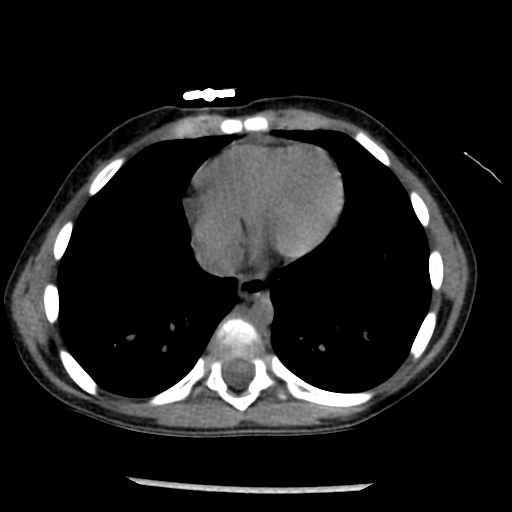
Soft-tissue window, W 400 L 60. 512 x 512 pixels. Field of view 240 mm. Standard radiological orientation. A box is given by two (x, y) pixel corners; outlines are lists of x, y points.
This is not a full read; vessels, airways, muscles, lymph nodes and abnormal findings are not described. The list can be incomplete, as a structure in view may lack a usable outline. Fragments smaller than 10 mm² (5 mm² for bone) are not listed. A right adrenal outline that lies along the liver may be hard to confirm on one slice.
Axial CT image, girl aged 4.
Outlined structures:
| Label | Position |
|---|---|
| Right lung | outline (210, 136) (228, 136) (231, 139) (211, 152) (192, 173) (181, 194) (181, 207) (195, 263) (207, 274) (235, 279) (235, 301) (218, 321) (193, 366) (178, 381) (158, 393) (142, 397) (115, 393) (94, 379) (70, 352) (64, 340) (58, 292) (60, 263) (78, 217) (125, 164) (145, 148) (159, 142) |
| Heart | outline (239, 143) (280, 146) (304, 143) (325, 149) (340, 175) (343, 207) (329, 232) (297, 259) (258, 272) (221, 276) (203, 268) (196, 259) (185, 197) (197, 172) (218, 152) |
| Spinal canal | (222, 358)-(255, 389) |
| Esophagus | (238, 275)-(268, 299) |
| Left lung | outline (295, 130) (340, 132) (365, 149) (402, 186) (427, 241) (427, 272) (431, 287) (427, 311) (399, 366) (381, 382) (361, 391) (331, 391) (305, 381) (281, 361) (272, 345) (274, 304) (270, 291) (273, 282) (279, 279) (276, 273) (308, 255) (332, 236) (346, 201) (342, 173) (334, 157) (320, 145) (284, 135) |
| Skeleton | (44, 285)-(58, 321); (54, 223)-(71, 258); outline (62, 352) (65, 352) (71, 356) (93, 381) (95, 385) (93, 393) (82, 388) (71, 377) (62, 361); (90, 160)-(121, 193); outline (200, 359) (203, 361) (203, 373) (191, 385) (189, 391) (185, 396) (180, 399) (162, 404) (153, 403) (153, 400) (158, 395) (183, 379) (194, 368); outline (254, 360) (260, 360) (263, 362) (265, 366) (265, 373) (272, 382) (268, 386) (261, 389) (255, 398) (243, 410) (238, 409) (224, 399) (217, 390) (212, 389) (208, 386) (207, 382) (212, 370) (211, 367) (214, 363) (218, 363) (220, 365) (221, 378) (226, 386) (226, 393) (235, 398) (248, 395) (250, 393) (249, 385) (255, 377) (256, 370); (220, 319)-(255, 342); (221, 120)-(241, 132); (244, 117)-(267, 129); outline (274, 357) (291, 373) (315, 388) (340, 394) (368, 394) (369, 397) (361, 403) (350, 406) (328, 406) (297, 397) (290, 391) (288, 383) (277, 375) (273, 370) (272, 359); outline (360, 133) (383, 150) (388, 159) (387, 164) (377, 158) (356, 138); (411, 193)-(428, 225); outline (430, 313) (432, 313) (435, 317) (434, 327) (424, 349) (418, 356) (416, 356) (412, 351) (412, 345) (422, 323); (429, 252)-(443, 288) |
| Outer skin contour | outline (274, 96) (317, 96) (366, 112) (392, 132) (439, 185) (465, 229) (477, 268) (469, 316) (450, 355) (422, 385) (384, 411) (360, 425) (332, 433) (176, 437) (111, 425) (61, 403) (26, 366) (1, 294) (24, 245) (64, 179) (101, 138) (119, 124) (149, 110) (166, 106) (238, 107) |